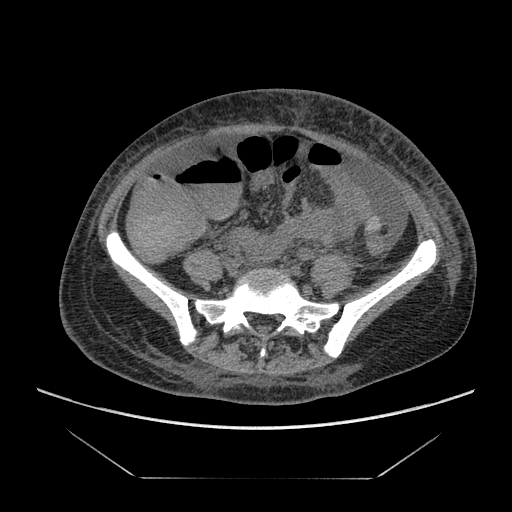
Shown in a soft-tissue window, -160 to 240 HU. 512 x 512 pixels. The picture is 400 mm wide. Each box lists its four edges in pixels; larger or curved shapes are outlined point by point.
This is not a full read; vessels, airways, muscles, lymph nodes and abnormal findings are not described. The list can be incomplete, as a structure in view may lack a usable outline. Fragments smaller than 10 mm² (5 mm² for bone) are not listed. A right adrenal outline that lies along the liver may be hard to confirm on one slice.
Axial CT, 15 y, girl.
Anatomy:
Large intestine at outline (282, 132) (301, 138) (296, 155) (285, 164) (245, 175) (237, 207) (229, 217) (206, 223) (204, 231) (194, 242) (162, 263) (150, 264) (137, 255) (128, 239) (125, 220) (133, 188) (142, 176) (156, 169) (174, 176) (205, 158) (230, 156) (236, 142) (243, 136); outline (376, 216) (380, 218) (384, 250) (380, 254) (372, 255) (366, 248) (364, 241) (364, 232) (366, 222) (370, 218). The small intestine is at outline (312, 142) (321, 142) (343, 154) (345, 167) (363, 190) (371, 215) (357, 226) (352, 238) (341, 243) (321, 246) (311, 239) (294, 237) (285, 252) (271, 263) (256, 265) (242, 261) (230, 249) (230, 231) (235, 226) (249, 226) (267, 235) (283, 222) (285, 191) (280, 173) (284, 168) (298, 163) (302, 172) (287, 208) (291, 217) (301, 211) (300, 199) (303, 197) (321, 207) (333, 203) (332, 192) (306, 160) (306, 150); outline (269, 170) (273, 171) (275, 176) (275, 182) (257, 191) (250, 192) (248, 188) (248, 179) (250, 176) (259, 172). Bones at outline (112, 233) (115, 233) (119, 237) (128, 252) (145, 270) (164, 285) (186, 298) (187, 310) (195, 331) (191, 341) (187, 343) (181, 341) (178, 325) (167, 304) (140, 279) (113, 260) (106, 244) (107, 238); outline (244, 284) (263, 296) (280, 286) (289, 284) (302, 299) (315, 304) (336, 304) (337, 310) (329, 317) (321, 319) (315, 330) (300, 333) (288, 325) (279, 328) (285, 319) (281, 313) (246, 311) (243, 314) (247, 324) (240, 323) (226, 331) (222, 322) (210, 322) (197, 309) (198, 300) (228, 299) (238, 287); outline (428, 240) (432, 241) (435, 245) (435, 259) (432, 264) (371, 305) (354, 323) (341, 351) (336, 356) (329, 354) (325, 346) (330, 332) (342, 316) (344, 307) (348, 303) (375, 291) (396, 276) (408, 264) (418, 247). The skin surface is at outline (266, 88) (310, 90) (352, 102) (399, 130) (433, 165) (456, 197) (469, 225) (475, 249) (475, 290) (465, 330) (448, 350) (423, 365) (344, 395) (293, 405) (247, 405) (173, 395) (139, 385) (100, 367) (66, 332) (59, 303) (66, 254) (96, 184) (131, 143) (169, 116) (210, 98).